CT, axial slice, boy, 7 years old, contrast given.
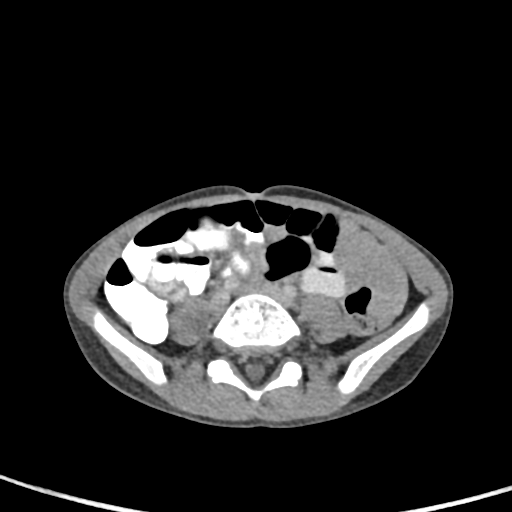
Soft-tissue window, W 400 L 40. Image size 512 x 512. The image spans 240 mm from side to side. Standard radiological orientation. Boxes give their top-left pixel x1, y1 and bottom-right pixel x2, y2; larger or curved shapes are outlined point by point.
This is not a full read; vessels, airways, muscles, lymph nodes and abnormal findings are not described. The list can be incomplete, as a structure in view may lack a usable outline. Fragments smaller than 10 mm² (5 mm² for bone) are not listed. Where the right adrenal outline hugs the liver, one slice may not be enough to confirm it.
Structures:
| Structure | Location |
|---|---|
| Small intestine | outline [250, 197, 332, 212, 355, 221, 370, 232, 396, 257, 405, 271, 408, 293, 402, 311, 387, 326, 376, 319, 371, 310, 376, 289, 364, 281, 337, 298, 303, 293, 297, 278, 312, 263, 313, 246, 296, 233, 285, 233, 264, 245, 262, 256, 265, 266, 254, 279, 213, 277, 199, 294, 177, 301, 158, 296, 140, 282, 122, 255, 136, 232, 170, 210]; 42.4 cm² |
| Large intestine | outline [117, 256, 125, 261, 132, 276, 139, 283, 158, 298, 167, 300, 168, 331, 163, 341, 153, 344, 137, 337, 107, 300, 104, 292, 104, 278, 110, 264]; x1=261 y1=234 x2=312 y2=282; x1=340 y1=283 x2=384 y2=335; 14.5 cm² |
| Bones | outline [98, 312, 118, 333, 161, 364, 165, 381, 156, 383, 149, 379, 127, 355, 111, 344, 100, 334, 94, 326, 94, 316]; outline [219, 359, 224, 360, 228, 364, 232, 373, 246, 387, 253, 391, 262, 391, 269, 383, 279, 376, 284, 364, 287, 362, 295, 362, 300, 367, 301, 374, 297, 380, 296, 385, 287, 385, 270, 390, 265, 390, 256, 400, 243, 389, 237, 386, 225, 382, 216, 383, 212, 380, 211, 376, 208, 374, 208, 365, 211, 362]; outline [252, 294, 267, 296, 279, 304, 297, 326, 299, 333, 279, 345, 232, 346, 216, 337, 214, 331, 230, 306, 241, 297]; outline [422, 304, 425, 305, 428, 311, 427, 321, 424, 326, 406, 336, 383, 353, 372, 364, 352, 391, 347, 393, 342, 392, 338, 385, 352, 361, 359, 355, 392, 336, 404, 326] |
| Skin surface | outline [283, 186, 320, 192, 373, 214, 415, 240, 444, 267, 452, 289, 451, 312, 441, 341, 421, 371, 405, 387, 370, 407, 337, 419, 290, 428, 239, 428, 199, 423, 140, 403, 106, 382, 83, 355, 66, 315, 64, 287, 79, 257, 118, 226, 190, 192, 228, 187, 255, 196] |